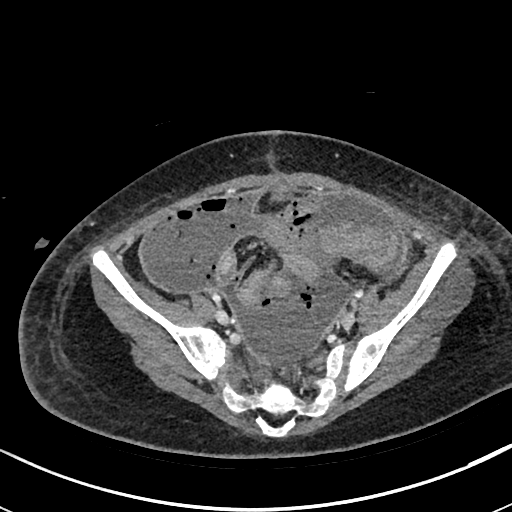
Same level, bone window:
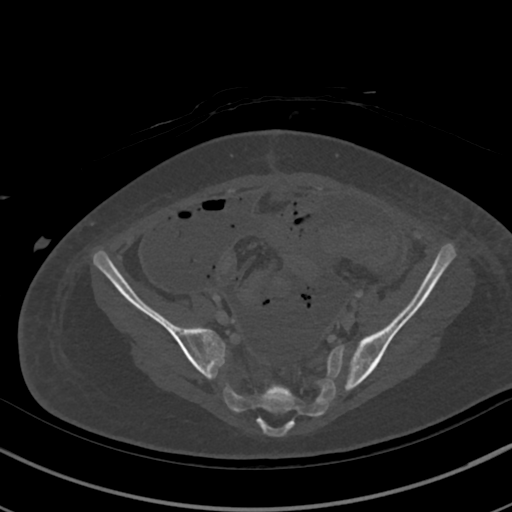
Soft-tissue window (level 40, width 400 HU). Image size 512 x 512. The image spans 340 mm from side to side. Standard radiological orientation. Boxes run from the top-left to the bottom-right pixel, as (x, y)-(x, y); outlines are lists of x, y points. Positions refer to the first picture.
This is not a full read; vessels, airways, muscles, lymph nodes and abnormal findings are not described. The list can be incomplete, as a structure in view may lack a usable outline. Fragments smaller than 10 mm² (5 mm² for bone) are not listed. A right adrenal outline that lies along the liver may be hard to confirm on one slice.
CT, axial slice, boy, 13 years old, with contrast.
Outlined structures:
| Structure | Location |
|---|---|
| Small intestine | outline (230, 250) (232, 251) (234, 256) (235, 269) (231, 277) (224, 281) (221, 279) (219, 271) (224, 256); outline (273, 259) (277, 261) (274, 273) (277, 276) (285, 279) (288, 284) (289, 291) (284, 295) (266, 294) (251, 303) (244, 303) (240, 298) (240, 290) (244, 281) (251, 272) (265, 270) (268, 267) (270, 261); outline (286, 254) (300, 254) (311, 260) (318, 269) (318, 277) (314, 280) (308, 281) (291, 271) (287, 267) (283, 259) (283, 257); 10.0 cm² |
| Bones | outline (100, 250) (107, 255) (136, 295) (168, 321) (180, 327) (199, 326) (208, 328) (217, 335) (225, 345) (225, 354) (224, 362) (217, 368) (214, 377) (209, 379) (197, 370) (172, 335) (118, 291) (94, 264) (93, 256); outline (341, 345) (343, 346) (342, 362) (337, 377) (333, 382) (335, 394) (328, 402) (324, 412) (318, 416) (299, 413) (295, 409) (270, 411) (260, 406) (237, 412) (231, 409) (224, 399) (223, 392) (226, 386) (239, 396) (260, 396) (272, 385) (279, 385) (287, 388) (295, 398) (313, 404) (321, 392) (321, 386) (318, 382) (322, 381) (328, 372) (328, 356) (337, 346); outline (258, 417) (260, 417) (268, 426) (274, 429) (282, 428) (286, 423) (292, 419) (294, 421) (294, 424) (283, 435) (269, 435) (264, 433) (256, 421); outline (448, 243) (453, 246) (455, 256) (439, 277) (425, 301) (394, 335) (375, 368) (356, 386) (346, 390) (344, 386) (349, 373) (350, 361) (360, 340) (385, 327) (411, 301) (439, 251) |
| Skin surface | outline (261, 130) (319, 134) (381, 154) (454, 190) (510, 230) (509, 391) (441, 423) (383, 443) (313, 457) (245, 461) (163, 453) (108, 439) (57, 418) (35, 399) (22, 372) (18, 323) (28, 289) (49, 248) (105, 200) (162, 162) (216, 138) |